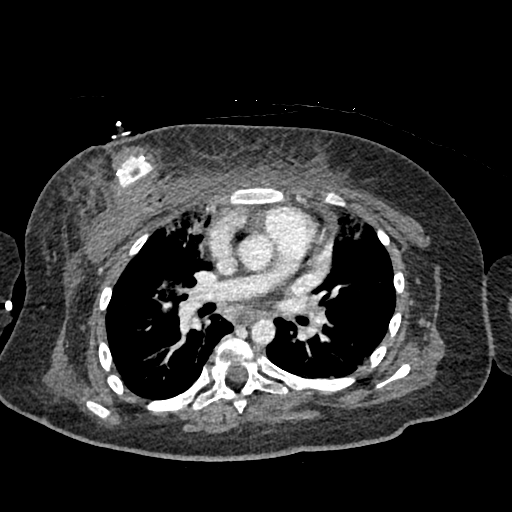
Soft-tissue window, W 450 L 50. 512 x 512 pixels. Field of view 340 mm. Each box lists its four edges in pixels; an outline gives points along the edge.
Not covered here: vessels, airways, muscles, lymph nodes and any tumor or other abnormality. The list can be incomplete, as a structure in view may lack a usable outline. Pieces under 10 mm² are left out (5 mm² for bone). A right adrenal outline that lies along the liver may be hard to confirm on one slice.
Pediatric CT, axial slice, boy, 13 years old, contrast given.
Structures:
Spinal canal: left=229, top=368, right=247, bottom=382. Right lung: outline (157, 230) (163, 230) (167, 236) (183, 230) (187, 241) (191, 236) (198, 238) (198, 256) (210, 266) (195, 271) (192, 275) (195, 281) (189, 287) (165, 279) (157, 288) (167, 294) (172, 291) (178, 296) (185, 295) (174, 309) (179, 320) (179, 338) (168, 347) (162, 363) (166, 364) (185, 343) (190, 331) (204, 332) (210, 325) (211, 315) (200, 313) (205, 305) (213, 305) (212, 313) (232, 326) (211, 349) (197, 378) (185, 390) (163, 399) (143, 397) (126, 385) (114, 362) (106, 330) (106, 314) (114, 286) (130, 261) with a hole (166, 299) (173, 302) (174, 308) (165, 314) (159, 301). Left lung: outline (357, 224) (367, 224) (374, 230) (391, 261) (395, 307) (385, 334) (371, 353) (346, 375) (303, 377) (291, 373) (273, 363) (266, 354) (266, 347) (276, 334) (274, 322) (281, 318) (293, 323) (296, 338) (303, 342) (316, 335) (323, 341) (326, 339) (322, 327) (328, 319) (320, 302) (326, 295) (335, 297) (341, 286) (338, 284) (319, 290) (318, 287) (330, 272) (334, 242) (342, 228). The heart is at outline (285, 207) (306, 213) (329, 237) (331, 253) (326, 275) (299, 295) (287, 285) (270, 293) (235, 300) (227, 298) (222, 293) (218, 269) (208, 251) (212, 225) (234, 209) (267, 211). The esophagus is at left=234, top=310, right=252, bottom=327. Bones: left=87, top=401, right=108, bottom=417; left=98, top=342, right=111, bottom=370; left=99, top=287, right=111, bottom=309; left=107, top=375, right=123, bottom=394; left=130, top=235, right=147, bottom=254; outline (205, 367) (207, 370) (207, 376) (209, 378) (208, 382) (200, 387) (194, 393) (191, 400) (179, 409) (154, 411) (148, 408) (148, 405) (154, 401) (167, 400) (184, 393) (197, 381); outline (230, 338) (239, 338) (247, 343) (252, 356) (247, 358) (246, 362) (256, 363) (263, 356) (280, 369) (300, 378) (312, 380) (352, 378) (353, 381) (345, 387) (332, 391) (312, 387) (296, 389) (282, 379) (269, 375) (258, 364) (256, 371) (263, 378) (280, 384) (287, 391) (274, 394) (255, 388) (250, 393) (244, 394) (242, 390) (248, 380) (248, 371) (244, 365) (235, 362) (227, 367) (224, 375) (225, 385) (235, 396) (229, 399) (220, 397) (207, 405) (194, 409) (193, 405) (199, 396) (213, 388) (216, 381) (211, 370) (216, 364) (217, 349); left=231, top=188, right=282, bottom=203; left=234, top=400, right=245, bottom=412; left=326, top=193, right=343, bottom=205; left=370, top=346, right=386, bottom=367; outline (404, 364) (407, 364) (410, 368) (409, 371) (403, 377) (399, 377) (389, 381) (381, 387) (377, 387) (378, 384) (390, 378); left=378, top=230, right=389, bottom=245; left=389, top=313, right=400, bottom=336; left=394, top=272, right=404, bottom=292. Skin surface at outline (213, 122) (294, 126) (351, 134) (390, 148) (425, 170) (467, 218) (484, 257) (493, 261) (510, 255) (511, 372) (494, 371) (475, 398) (459, 411) (417, 423) (386, 441) (242, 462) (181, 461) (99, 447) (64, 435) (3, 405) (0, 402) (0, 352) (4, 338) (0, 327) (1, 232) (14, 238) (21, 237) (39, 195) (54, 174) (71, 158) (105, 142) (118, 131) (143, 132) (180, 124).